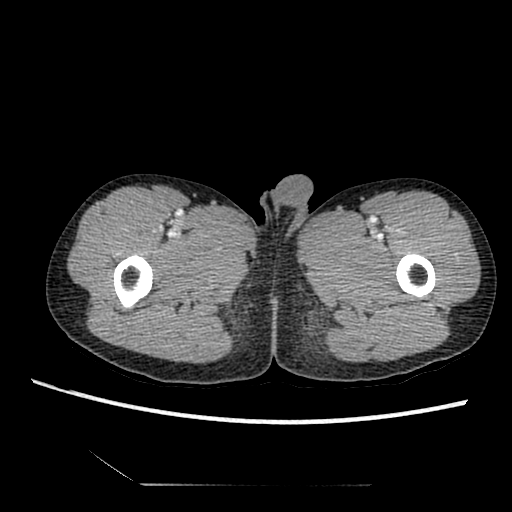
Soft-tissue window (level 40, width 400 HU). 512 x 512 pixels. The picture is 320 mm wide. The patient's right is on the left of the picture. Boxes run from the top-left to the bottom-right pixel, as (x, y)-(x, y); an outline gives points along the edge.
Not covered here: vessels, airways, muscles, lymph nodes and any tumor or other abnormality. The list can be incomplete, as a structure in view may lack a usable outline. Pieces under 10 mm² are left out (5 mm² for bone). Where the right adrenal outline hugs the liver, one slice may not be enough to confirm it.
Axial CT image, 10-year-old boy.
Outlined structures:
| Structure | Location |
|---|---|
| Gonad | (271, 173)-(313, 207) |
| Bone | (113, 255)-(152, 307); (395, 253)-(436, 296) |
| Body surface (skin) | outline (296, 172) (303, 172) (313, 180) (312, 196) (316, 202) (353, 186) (392, 178) (428, 180) (459, 198) (481, 226) (495, 264) (493, 306) (477, 341) (454, 357) (405, 375) (377, 381) (320, 382) (272, 367) (253, 379) (193, 385) (155, 381) (115, 367) (77, 345) (56, 323) (46, 296) (46, 277) (52, 252) (75, 212) (104, 184) (132, 174) (182, 178) (216, 190) (255, 215) (265, 193) (285, 175) (295, 175) |